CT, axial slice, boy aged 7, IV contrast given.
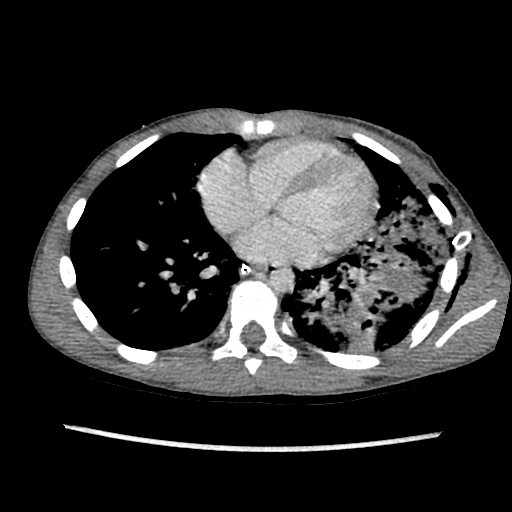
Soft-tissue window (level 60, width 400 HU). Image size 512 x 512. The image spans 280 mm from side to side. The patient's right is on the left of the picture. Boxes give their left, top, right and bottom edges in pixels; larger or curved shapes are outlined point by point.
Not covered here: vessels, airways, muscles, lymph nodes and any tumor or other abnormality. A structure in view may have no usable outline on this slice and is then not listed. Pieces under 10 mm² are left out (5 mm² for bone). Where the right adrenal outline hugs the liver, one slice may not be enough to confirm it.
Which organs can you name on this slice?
Right lung, heart, esophagus, vertebral canal and left lung.
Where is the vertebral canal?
At left=241, top=324, right=264, bottom=347.
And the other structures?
Right lung: outline (177, 132) (235, 134) (239, 137) (238, 142) (223, 149) (201, 168) (193, 186) (211, 227) (241, 261) (237, 269) (239, 278) (230, 286) (221, 319) (207, 336) (166, 349) (141, 349) (127, 345) (107, 332) (82, 299) (70, 257) (70, 240) (88, 198) (100, 183) (158, 140) with a hole (138, 239) (148, 245) (145, 251) (138, 247) with a hole (210, 264) (220, 271) (204, 280) (199, 272) with a hole (164, 269) (173, 272) (167, 280) (158, 275) with a hole (171, 281) (180, 286) (178, 294) (171, 292) (168, 285) with a hole (194, 287) (196, 297) (188, 302) (185, 295); area 75.8 cm²
Heart: outline (284, 135) (317, 136) (345, 146) (364, 163) (375, 189) (373, 212) (355, 242) (336, 257) (306, 267) (271, 265) (237, 253) (209, 221) (200, 198) (200, 176) (216, 156) (239, 144); area 55.4 cm²
Esophagus: left=237, top=262, right=256, bottom=277
Left lung: outline (346, 138) (401, 166) (425, 194) (442, 229) (432, 237) (443, 266) (433, 299) (408, 335) (384, 351) (377, 350) (374, 345) (379, 316) (374, 310) (386, 308) (394, 298) (399, 301) (412, 299) (421, 284) (414, 266) (400, 253) (390, 250) (375, 252) (363, 266) (352, 268) (349, 277) (354, 287) (348, 301) (337, 301) (329, 285) (325, 281) (320, 283) (317, 294) (323, 299) (324, 317) (341, 329) (349, 340) (347, 347) (340, 351) (325, 351) (300, 341) (291, 319) (279, 305) (282, 296) (293, 288) (295, 269) (321, 266) (359, 242) (371, 241) (375, 237) (374, 217) (379, 207) (376, 186) (367, 167) (346, 145) (343, 140); area 39.2 cm²
Bone: left=59, top=256, right=75, bottom=287; left=67, top=199, right=85, bottom=229; outline (76, 299) (80, 300) (88, 308) (95, 318) (96, 324) (91, 330) (87, 329) (84, 326) (73, 308) (73, 302); outline (155, 135) (157, 137) (153, 142) (128, 161) (119, 166) (116, 164) (118, 159) (136, 144); left=118, top=345, right=154, bottom=364; outline (247, 281) (260, 281) (270, 289) (276, 298) (276, 307) (272, 316) (273, 326) (280, 339) (296, 351) (291, 362) (289, 363) (276, 355) (266, 355) (260, 350) (260, 346) (266, 339) (266, 334) (262, 326) (254, 319) (244, 325) (239, 334) (239, 340) (246, 348) (246, 352) (241, 357) (213, 358) (214, 351) (229, 341) (230, 330) (233, 327) (230, 312) (234, 290) (241, 283); left=241, top=120, right=253, bottom=133; left=245, top=358, right=261, bottom=373; left=256, top=120, right=274, bottom=134; left=281, top=322, right=290, bottom=333; left=325, top=352, right=378, bottom=369; outline (355, 133) (364, 135) (379, 143) (395, 155) (399, 161) (392, 161) (366, 145) (361, 144) (353, 136); outline (435, 310) (438, 312) (438, 317) (433, 327) (420, 342) (412, 346) (411, 344) (413, 341) (413, 329) (424, 316); outline (432, 195) (436, 197) (447, 209) (451, 216) (450, 223) (448, 224) (442, 222) (434, 212) (428, 200) (429, 197); outline (493, 299) (496, 301) (493, 307) (480, 317) (460, 326) (440, 346) (436, 345) (435, 343) (462, 316) (480, 306) (483, 306); left=440, top=258, right=457, bottom=291
Body surface (skin): outline (216, 107) (251, 112) (299, 109) (348, 116) (393, 130) (424, 150) (470, 207) (510, 267) (510, 301) (489, 352) (473, 363) (445, 373) (347, 395) (214, 397) (159, 389) (110, 375) (82, 365) (52, 347) (32, 323) (27, 288) (36, 247) (65, 193) (88, 165) (120, 138) (175, 114)